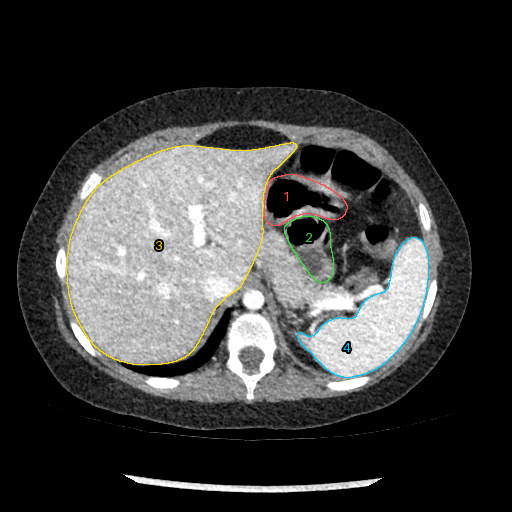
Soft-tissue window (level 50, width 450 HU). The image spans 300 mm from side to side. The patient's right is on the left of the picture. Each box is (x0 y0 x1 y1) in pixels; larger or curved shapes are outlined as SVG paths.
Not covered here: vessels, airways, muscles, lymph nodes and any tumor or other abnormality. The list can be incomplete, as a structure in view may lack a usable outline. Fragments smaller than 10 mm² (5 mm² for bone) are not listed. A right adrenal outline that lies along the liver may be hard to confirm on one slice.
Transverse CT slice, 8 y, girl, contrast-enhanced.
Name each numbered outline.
1: stomach
2: small intestine
3: liver
4: spleen
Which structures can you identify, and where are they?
Right lung: (142 366 174 375); outline M225 314H227L228 316L225 331L223 333V336L219 340L217 346L209 356V358L194 369L185 370L181 364H186L207 344L216 327L220 323L222 317Z. Liver at outline M290 142L295 143L296 148L272 172L265 185L263 233L253 263L241 286L215 308L194 349L185 357L168 363L132 364L114 359L95 347L73 312L66 273L72 229L95 188L137 160L175 146L251 150Z. Spleen: outline M411 237L423 242L428 256L425 299L411 333L385 363L372 371L352 377L330 372L300 343L297 333L310 336L328 320L354 317L364 300L388 287L394 255Z. The stomach is at outline M285 174H296L330 188L345 201L347 205L345 214L338 219H329L316 214L304 213L296 215L279 225L268 223L264 216L266 188L272 178Z. Pancreas at outline M269 229L283 236L306 273L315 282L345 286L351 290V293L327 297L302 308H293L286 304L279 295L260 254L264 237Z. The small intestine is at outline M301 216L317 217L323 220L329 228L333 271L331 277L324 282L320 283L316 281L309 274L292 249L284 233V226L291 220Z. The large intestine is at outline M307 143L344 147L355 152L386 174L393 187L392 194L387 198L366 196L327 177L301 168L297 163V153L299 148Z; outline M364 264H367L376 270L380 275V280L378 283L368 285L360 292L355 293L348 285L342 282V279L348 274L360 268Z; outline M376 221H381L388 225L395 237V243L397 247L390 261L387 263H383L365 255L358 242V237L361 229L367 224Z. Bones at (56 249 66 277); outline M72 323L76 324L87 338L94 350V355L87 351L79 342L72 329Z; (80 173 101 198); outline M150 378L174 379L177 380L178 383L175 387L160 389L155 388L147 383L146 381Z; outline M250 313L258 314L268 322L275 344L272 355L274 364L272 368L256 382L251 399L246 396L248 389L243 380L228 366L230 357L228 341L232 324L240 316Z with a hole M246 345H256L264 352V358L260 364V371L250 376L242 371V365L237 357L238 351Z; outline M355 377H366L368 379L364 384L348 390H333L328 386L330 382L343 381Z; (419 204 430 229); (423 280 436 317). Skin surface at outline M251 86L337 92L388 115L414 137L451 194L469 239V294L454 336L427 374L396 401L375 411L314 429L195 431L114 413L81 400L61 385L41 357L26 327L18 296V251L42 190L67 150L93 126L125 107L175 90Z.